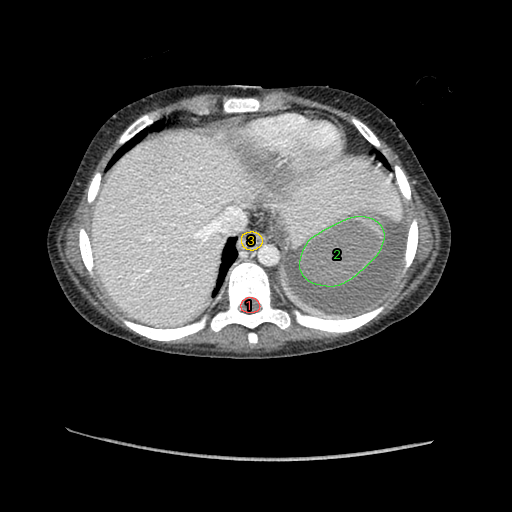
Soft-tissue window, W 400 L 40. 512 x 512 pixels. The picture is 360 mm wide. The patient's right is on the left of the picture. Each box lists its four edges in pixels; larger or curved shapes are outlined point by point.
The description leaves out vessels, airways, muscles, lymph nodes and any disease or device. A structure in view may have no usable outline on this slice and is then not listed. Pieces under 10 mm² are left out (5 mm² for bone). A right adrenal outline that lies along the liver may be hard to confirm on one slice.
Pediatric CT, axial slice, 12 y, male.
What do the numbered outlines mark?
1: vertebral canal
2: stomach
3: esophagus
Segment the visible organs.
Vertebral canal: left=240, top=297, right=260, bottom=312
Right lung: outline (139, 134) (142, 135) (141, 138) (124, 153) (115, 158) (114, 156) (118, 150) (128, 141); outline (231, 238) (235, 241) (234, 246) (237, 255) (227, 269) (222, 281) (219, 282) (218, 276) (220, 272) (220, 266) (222, 263) (222, 254) (228, 240)
Heart: outline (286, 111) (313, 112) (338, 123) (344, 138) (340, 154) (291, 177) (275, 177) (265, 172) (235, 141) (234, 129) (249, 116)
Esophagus: left=241, top=231, right=262, bottom=250
Liver: outline (173, 132) (201, 132) (228, 142) (251, 170) (259, 195) (244, 228) (223, 241) (211, 295) (202, 313) (188, 323) (161, 327) (132, 319) (108, 296) (94, 262) (92, 215) (104, 183) (117, 162) (140, 144); outline (353, 155) (372, 161) (390, 178) (401, 201) (402, 220) (396, 222) (368, 212) (353, 213) (321, 228) (293, 247) (276, 210) (278, 196) (294, 180) (330, 162)
Stomach: outline (354, 216) (369, 217) (381, 225) (384, 239) (377, 255) (355, 276) (339, 285) (326, 286) (308, 281) (299, 269) (300, 256) (307, 241) (322, 230)
Bone: left=79, top=230, right=92, bottom=269; left=88, top=174, right=100, bottom=201; outline (144, 116) (147, 116) (152, 121) (128, 139) (121, 142) (120, 139) (124, 133) (134, 123); outline (202, 321) (204, 321) (204, 324) (197, 331) (177, 339) (166, 341) (156, 340) (142, 335) (133, 330) (127, 324) (129, 322) (157, 329) (173, 329) (198, 324); outline (246, 262) (255, 264) (264, 272) (269, 285) (269, 306) (273, 310) (280, 310) (277, 313) (278, 315) (283, 312) (287, 314) (289, 318) (289, 325) (287, 327) (283, 329) (271, 321) (263, 321) (254, 327) (248, 327) (240, 323) (228, 323) (217, 331) (212, 329) (212, 320) (218, 314) (225, 313) (230, 309) (228, 290) (232, 270) with a hole (247, 296) (255, 297) (259, 301) (262, 306) (260, 312) (248, 315) (237, 310) (237, 306); left=224, top=99, right=259, bottom=111; left=248, top=334, right=257, bottom=343; outline (375, 310) (379, 311) (370, 320) (355, 329) (345, 332) (329, 332) (308, 327) (301, 324) (297, 320) (296, 314) (297, 312) (301, 316) (318, 317) (322, 319) (349, 319); outline (353, 120) (356, 120) (364, 125) (375, 136) (379, 145) (375, 145) (370, 142) (361, 133); outline (397, 166) (402, 171) (409, 185) (410, 195) (408, 198) (402, 193) (397, 183) (395, 169); left=405, top=222, right=418, bottom=265
Body surface (skin): outline (232, 84) (262, 88) (336, 88) (368, 101) (396, 125) (439, 197) (451, 235) (441, 276) (429, 296) (414, 311) (369, 337) (333, 349) (287, 357) (235, 359) (182, 355) (142, 347) (102, 331) (74, 308) (52, 268) (48, 231) (98, 130) (116, 112) (155, 92) (178, 86)